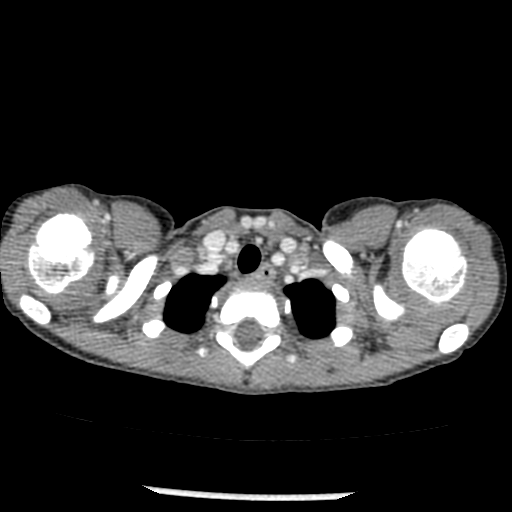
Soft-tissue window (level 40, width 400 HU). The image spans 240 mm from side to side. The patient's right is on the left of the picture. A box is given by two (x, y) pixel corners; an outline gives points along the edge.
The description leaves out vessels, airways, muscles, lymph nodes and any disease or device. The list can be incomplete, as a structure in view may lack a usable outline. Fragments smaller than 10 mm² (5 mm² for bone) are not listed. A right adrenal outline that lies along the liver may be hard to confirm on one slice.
Axial CT, 7 y, female, with intravenous and oral contrast.
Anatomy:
Vertebral canal: outline (245, 319) (254, 320) (261, 328) (261, 333) (257, 342) (249, 347) (242, 345) (240, 343) (236, 333) (237, 325). Right lung at outline (192, 273) (202, 276) (222, 276) (225, 280) (211, 295) (201, 325) (193, 331) (184, 332) (174, 329) (166, 323) (164, 320) (164, 310) (171, 289) (183, 277). Left lung at outline (307, 279) (319, 281) (332, 294) (334, 299) (334, 325) (326, 335) (316, 338) (308, 337) (300, 331) (292, 311) (291, 301) (284, 291) (290, 284). Esophagus: (255, 263)-(275, 280). Bone at outline (24, 295) (38, 301) (47, 309) (49, 312) (49, 320) (46, 323) (40, 323) (36, 321) (24, 311) (20, 305) (20, 299); outline (58, 214) (73, 214) (82, 220) (91, 238) (84, 249) (92, 253) (93, 259) (81, 277) (70, 281) (61, 291) (51, 293) (36, 282) (30, 271) (28, 258) (30, 248) (38, 245) (36, 235) (39, 229); outline (150, 256) (154, 256) (156, 258) (155, 267) (146, 286) (137, 299) (125, 311) (115, 317) (100, 322) (95, 321) (94, 317) (97, 313) (123, 288) (133, 268) (139, 262); (106, 276)-(118, 294); (142, 319)-(164, 338); (153, 281)-(171, 299); outline (228, 330) (232, 338) (232, 344) (242, 352) (252, 352) (259, 348) (267, 337) (267, 334) (278, 335) (280, 341) (273, 349) (265, 353) (252, 364) (246, 366) (218, 342) (216, 334) (219, 331); outline (238, 291) (263, 292) (270, 295) (276, 304) (279, 316) (278, 323) (274, 327) (270, 328) (262, 325) (252, 316) (246, 316) (239, 321) (230, 324) (224, 324) (221, 322) (219, 320) (220, 313) (224, 304) (234, 293); outline (329, 240) (339, 244) (350, 255) (352, 259) (352, 266) (350, 268) (349, 274) (338, 271) (325, 256) (323, 252) (323, 247) (324, 244); (331, 326)-(352, 346); (332, 284)-(349, 302); outline (375, 286) (381, 287) (383, 292) (391, 300) (403, 308) (402, 313) (396, 318) (386, 319) (378, 313) (375, 307) (373, 297); outline (424, 229) (436, 229) (450, 235) (457, 244) (459, 254) (465, 260) (466, 265) (463, 283) (458, 291) (447, 300) (438, 303) (411, 288) (402, 271) (406, 245); outline (456, 324) (464, 324) (467, 327) (468, 333) (466, 338) (455, 349) (448, 352) (441, 351) (439, 348) (439, 343) (442, 334) (450, 326). Body surface (skin): outline (65, 184) (145, 198) (182, 219) (232, 206) (284, 210) (312, 220) (341, 202) (360, 197) (446, 200) (475, 215) (495, 232) (509, 265) (510, 286) (494, 321) (472, 346) (447, 363) (387, 385) (251, 395) (119, 371) (88, 363) (50, 345) (23, 325) (1, 300) (1, 215) (14, 201) (29, 192).